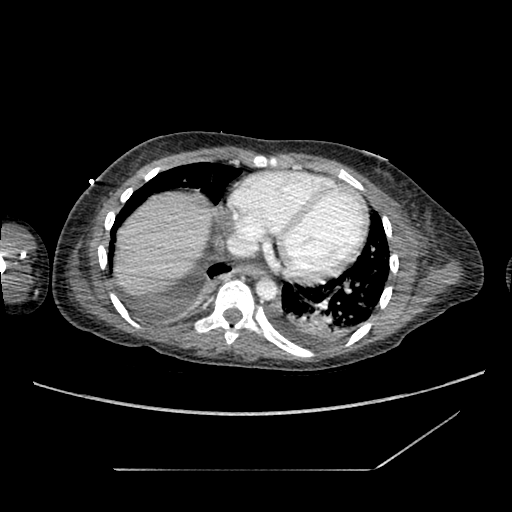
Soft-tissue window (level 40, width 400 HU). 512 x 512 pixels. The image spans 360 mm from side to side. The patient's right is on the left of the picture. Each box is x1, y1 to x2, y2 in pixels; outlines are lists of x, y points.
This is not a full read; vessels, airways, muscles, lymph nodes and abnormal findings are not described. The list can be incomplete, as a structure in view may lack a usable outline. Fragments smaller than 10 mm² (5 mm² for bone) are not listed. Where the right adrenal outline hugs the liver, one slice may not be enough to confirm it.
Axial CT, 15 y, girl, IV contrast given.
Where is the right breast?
Outline [185, 132, 198, 134, 202, 139, 201, 143, 194, 147, 167, 153, 140, 166, 133, 167, 129, 164, 130, 155, 149, 140, 164, 135].
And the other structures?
Spinal canal: x1=225 y1=308 x2=241 y2=322
Right lung: outline [196, 162, 224, 163, 237, 168, 239, 174, 228, 185, 216, 203, 196, 188, 179, 188, 152, 194, 116, 230, 113, 254, 110, 258, 111, 231, 117, 215, 132, 194, 160, 172]; x1=208 y1=263 x2=227 y2=277
Left lung: outline [374, 212, 381, 220, 387, 241, 389, 253, 387, 278, 367, 318, 353, 324, 336, 323, 329, 307, 330, 300, 339, 289, 347, 294, 352, 290, 346, 282, 332, 289, 327, 287, 327, 284, 349, 268, 362, 252, 370, 229, 370, 216]
Heart: outline [276, 169, 310, 172, 339, 180, 356, 190, 367, 204, 369, 227, 365, 243, 356, 258, 333, 277, 311, 283, 290, 280, 237, 255, 228, 247, 220, 222, 220, 208, 226, 190, 242, 176]
Esophagus: x1=249 y1=267 x2=265 y2=278
Left breast: outline [342, 146, 369, 152, 391, 164, 403, 175, 405, 181, 404, 185, 401, 187, 394, 187, 348, 161, 338, 152, 338, 150]
Liver: outline [166, 192, 194, 194, 206, 201, 213, 221, 209, 239, 195, 264, 169, 288, 149, 297, 133, 296, 121, 288, 115, 276, 116, 240, 124, 224, 144, 202]
Skeleton: x1=1 y1=253 x2=6 y2=271; x1=98 y1=246 x2=106 y2=268; x1=104 y1=212 x2=114 y2=229; outline [111, 294, 113, 294, 118, 299, 126, 310, 129, 318, 138, 326, 137, 327, 131, 324, 116, 309, 111, 299]; x1=120 y1=188 x2=132 y2=201; x1=144 y1=167 x2=159 y2=180; outline [233, 281, 240, 281, 248, 289, 253, 300, 253, 311, 251, 318, 257, 328, 257, 331, 243, 325, 239, 328, 235, 327, 235, 325, 243, 317, 242, 312, 235, 305, 228, 307, 222, 313, 229, 326, 227, 329, 220, 325, 207, 331, 198, 331, 196, 328, 197, 322, 209, 317, 213, 313, 220, 288, 226, 283]; x1=224 y1=331 x2=237 y2=343; x1=254 y1=156 x2=266 y2=165; outline [260, 307, 263, 310, 268, 322, 280, 335, 293, 344, 307, 350, 312, 354, 309, 356, 298, 356, 282, 349, 269, 340, 264, 335, 264, 332, 256, 319, 256, 314, 258, 308]; x1=270 y1=159 x2=275 y2=164; x1=339 y1=169 x2=362 y2=189; outline [367, 323, 370, 324, 367, 332, 356, 341, 347, 345, 352, 335]; x1=380 y1=287 x2=391 y2=308; x1=383 y1=216 x2=391 y2=236; x1=390 y1=254 x2=398 y2=272
Outer skin contour: outline [178, 132, 221, 132, 263, 140, 319, 140, 343, 144, 384, 158, 470, 234, 483, 265, 479, 290, 471, 298, 413, 330, 391, 350, 349, 365, 317, 371, 242, 369, 191, 363, 148, 347, 122, 345, 76, 327, 50, 300, 23, 315, 11, 313, 1, 296, 1, 223, 8, 218, 21, 220, 51, 247, 73, 206, 96, 177, 135, 146]